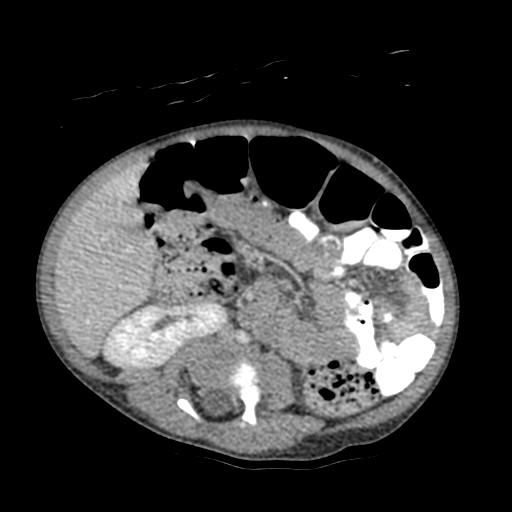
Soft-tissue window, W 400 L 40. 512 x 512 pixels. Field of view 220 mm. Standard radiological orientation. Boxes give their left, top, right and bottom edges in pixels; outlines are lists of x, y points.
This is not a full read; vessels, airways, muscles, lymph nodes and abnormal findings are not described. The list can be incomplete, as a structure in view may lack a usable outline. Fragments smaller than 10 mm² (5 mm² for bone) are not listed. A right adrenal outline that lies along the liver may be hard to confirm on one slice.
Axial CT image, boy, younger than 2 years, with intravenous and oral contrast.
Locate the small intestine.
Outline (250, 175) (269, 201) (289, 211) (311, 207) (326, 230) (343, 235) (354, 233) (368, 223) (374, 204) (384, 192) (393, 192) (402, 199) (415, 223) (423, 230) (437, 260) (443, 286) (443, 317) (433, 354) (401, 391) (386, 395) (369, 367) (351, 365) (340, 356) (328, 357) (304, 368) (238, 323) (237, 312) (257, 300) (253, 286) (263, 276) (273, 277) (302, 321) (313, 323) (317, 319) (314, 299) (307, 284) (313, 277) (311, 269) (304, 272) (294, 269) (267, 248) (248, 241) (237, 228) (216, 223) (208, 214) (204, 196) (196, 189) (186, 192) (185, 183) (195, 182) (201, 190) (220, 197) (240, 196) (248, 189); 52.4 cm².
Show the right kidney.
Outline (187, 303) (217, 304) (225, 309) (228, 320) (209, 335) (189, 338) (165, 362) (155, 367) (119, 367) (104, 357) (102, 347) (106, 336) (127, 316) (151, 305) (174, 306); 10.0 cm².
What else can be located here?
Liver: outline (141, 161) (145, 165) (135, 185) (134, 202) (140, 223) (152, 244) (149, 292) (143, 301) (108, 327) (97, 354) (88, 358) (77, 348) (60, 321) (54, 285) (58, 249) (68, 225) (89, 197) (114, 175); 22.8 cm²
Large intestine: outline (220, 135) (306, 136) (385, 189) (371, 206) (365, 224) (354, 231) (342, 233) (328, 229) (312, 205) (289, 209) (266, 197) (251, 171) (245, 190) (236, 195) (221, 195) (202, 188) (195, 180) (187, 180) (184, 182) (185, 194) (198, 192) (206, 203) (206, 214) (213, 222) (220, 228) (239, 233) (239, 249) (235, 256) (241, 288) (225, 304) (215, 301) (183, 301) (170, 305) (152, 302) (154, 243) (138, 212) (138, 180) (152, 154) (159, 148); outline (334, 358) (339, 358) (357, 369) (368, 369) (373, 374) (384, 396) (383, 399) (376, 405) (345, 418) (326, 419) (310, 412) (304, 402) (302, 376) (306, 370); 48.6 cm²
Bones: left=177, top=399, right=197, bottom=418; outline (242, 364) (250, 366) (253, 369) (253, 377) (255, 380) (251, 381) (258, 391) (258, 398) (253, 407) (255, 417) (254, 424) (251, 424) (242, 418) (246, 410) (246, 405) (241, 397) (240, 391) (242, 388) (240, 385) (234, 382) (233, 378)
Skin surface: outline (234, 120) (272, 122) (300, 128) (340, 140) (375, 157) (411, 193) (445, 247) (455, 276) (458, 300) (457, 328) (449, 358) (423, 402) (397, 428) (379, 439) (304, 460) (244, 459) (185, 443) (145, 427) (111, 405) (66, 366) (52, 345) (42, 292) (42, 267) (56, 215) (68, 197) (94, 171) (135, 146) (189, 128)